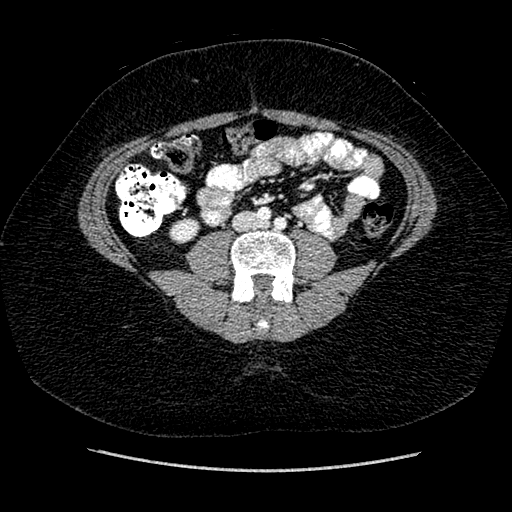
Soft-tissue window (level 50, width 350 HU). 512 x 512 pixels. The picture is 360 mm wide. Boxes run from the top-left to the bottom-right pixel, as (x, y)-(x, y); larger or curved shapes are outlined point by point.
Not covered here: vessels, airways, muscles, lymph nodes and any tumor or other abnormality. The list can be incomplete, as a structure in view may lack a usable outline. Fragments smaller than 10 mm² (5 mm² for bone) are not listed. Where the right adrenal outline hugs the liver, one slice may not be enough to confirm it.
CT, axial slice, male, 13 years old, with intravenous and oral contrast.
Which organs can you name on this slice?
Small bowel, large bowel and right kidney.
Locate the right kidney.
Outline (187, 218) (196, 220) (198, 222) (199, 228) (196, 234) (191, 239) (184, 242) (179, 243) (173, 241) (169, 236) (170, 226) (179, 220).
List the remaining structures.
- Small bowel: outline (311, 132) (330, 132) (336, 138) (343, 138) (356, 147) (379, 155) (384, 165) (378, 180) (378, 196) (364, 201) (358, 217) (348, 223) (344, 234) (335, 242) (311, 231) (290, 209) (320, 193) (335, 216) (344, 211) (347, 185) (362, 170) (337, 169) (323, 159) (298, 166) (285, 162) (280, 172) (262, 176) (235, 191) (231, 213) (224, 222) (210, 227) (201, 220) (196, 190) (205, 185) (210, 169) (223, 163) (240, 164) (255, 146) (277, 137) (298, 138)
- Large bowel: outline (185, 133) (198, 136) (202, 149) (195, 155) (193, 167) (188, 173) (176, 174) (179, 180) (186, 181) (190, 187) (183, 202) (173, 211) (164, 214) (154, 231) (142, 236) (129, 233) (119, 219) (121, 200) (115, 189) (118, 174) (128, 164) (140, 164) (152, 172) (167, 170) (168, 163) (154, 157) (151, 147) (157, 141) (170, 141); outline (255, 118) (270, 118) (274, 120) (279, 127) (277, 134) (271, 139) (257, 142) (251, 145) (247, 152) (242, 156) (237, 157) (233, 155) (229, 146) (221, 139) (221, 131) (227, 126) (232, 126) (239, 122) (243, 123); outline (370, 200) (377, 203) (391, 203) (394, 208) (394, 214) (391, 222) (381, 234) (373, 238) (367, 245) (362, 245) (360, 243) (360, 238) (363, 234) (362, 210) (365, 203)
- Bone: outline (255, 232) (282, 235) (289, 240) (293, 247) (294, 263) (291, 272) (293, 280) (289, 301) (273, 297) (272, 282) (275, 276) (269, 273) (255, 273) (250, 276) (253, 282) (253, 295) (248, 301) (235, 300) (232, 296) (236, 275) (232, 261) (232, 247) (236, 240) (244, 234); (258, 321)-(267, 327)
- Body surface (skin): outline (258, 38) (320, 42) (370, 60) (423, 105) (500, 194) (510, 217) (510, 294) (493, 349) (479, 379) (467, 397) (451, 409) (409, 427) (365, 435) (305, 431) (232, 439) (154, 439) (92, 421) (47, 396) (32, 379) (16, 344) (1, 294) (1, 228) (19, 197) (94, 99) (124, 73) (176, 50) (227, 40)